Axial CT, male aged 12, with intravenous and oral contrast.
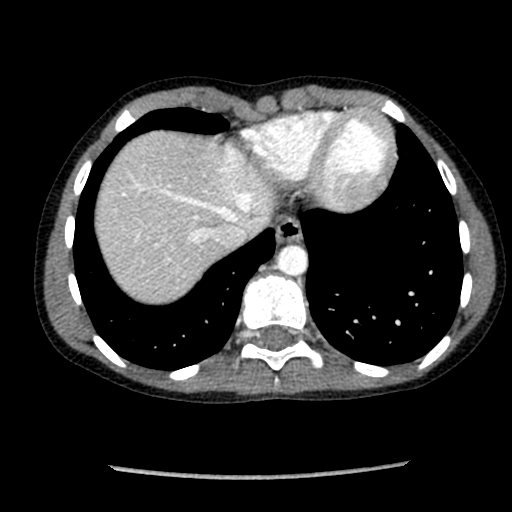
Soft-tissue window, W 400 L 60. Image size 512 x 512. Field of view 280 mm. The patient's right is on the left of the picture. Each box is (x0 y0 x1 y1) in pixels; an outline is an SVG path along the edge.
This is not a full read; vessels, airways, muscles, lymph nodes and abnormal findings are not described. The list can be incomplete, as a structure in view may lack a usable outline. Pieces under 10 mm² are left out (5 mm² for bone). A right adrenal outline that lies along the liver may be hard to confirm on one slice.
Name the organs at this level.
Spinal canal, right lung, left lung, heart, esophagus and liver.
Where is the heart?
Outline M342 108H363L380 114L391 126L395 137V158L389 177L382 190L361 207L335 210L288 195L257 175L238 152V137L250 126L296 113Z.
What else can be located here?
Spinal canal: (260 326 291 348)
Right lung: outline M171 108H190L215 114L225 121V126L213 133L166 127L149 129L128 139L111 158L95 193L91 225L101 261L113 284L136 304L167 307L185 298L215 264L266 230L273 233L274 247L272 254L257 266L243 286L233 327L220 348L189 365L160 369L122 356L96 329L78 285L74 235L80 198L97 159L121 132L143 116Z
Left lung: outline M401 124L429 156L451 200L461 251V286L453 318L433 346L407 361L369 363L333 345L312 315L306 290L311 259L302 219L306 213L315 210L351 216L378 200L389 187L400 159L398 127Z
Esophagus: (276 218 300 243)
Liver: outline M153 131L195 134L228 142L243 163L277 198L272 217L257 234L214 260L183 294L163 303L139 301L121 287L106 263L95 230L98 193L110 164L127 143Z
Bones: (65 216 74 247); (68 274 80 304); (74 161 90 194); outline M94 336H98L117 355L123 362L124 366H120L114 363L105 356L95 344L93 339Z; (115 110 134 130); (170 365 198 380); outline M300 340L320 356L322 363L319 367H316L312 359L307 356H292L288 358L279 369H274L264 359L260 357H243L241 354L244 346L249 343L253 344L258 348L278 352L287 347L293 346Z; outline M269 275L280 280L292 281L300 289L305 309V321L300 329L278 323L250 328L245 323L243 313L247 288L252 282Z; (355 362 387 377); (382 100 404 121); outline M446 336L449 338V343L444 351L428 365L420 368L419 366L424 358Z; (438 160 456 194); (459 221 470 252); (461 274 471 306)
Skin surface: outline M306 75L356 78L395 91L451 139L477 174L495 212L508 268L501 304L478 345L452 369L420 387L332 401L280 399L192 403L163 399L121 387L62 356L49 341L38 316L33 286L34 257L44 203L62 164L81 136L122 95L155 80L203 76L257 84Z